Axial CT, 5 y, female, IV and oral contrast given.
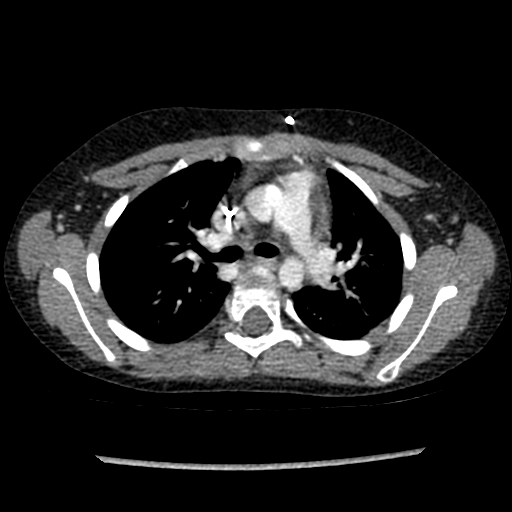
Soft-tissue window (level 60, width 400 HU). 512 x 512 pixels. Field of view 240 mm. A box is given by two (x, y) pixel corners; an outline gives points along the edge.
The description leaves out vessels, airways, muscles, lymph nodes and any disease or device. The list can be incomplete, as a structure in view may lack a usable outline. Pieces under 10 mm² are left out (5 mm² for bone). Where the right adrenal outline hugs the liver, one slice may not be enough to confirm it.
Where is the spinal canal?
Outline (256, 307) (261, 308) (265, 312) (269, 319) (268, 324) (259, 333) (249, 334) (246, 333) (243, 329) (243, 319) (248, 310).
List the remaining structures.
- Right breast: outline (166, 108) (207, 110) (216, 119) (215, 130) (204, 136) (172, 140) (147, 147) (86, 175) (78, 175) (71, 170) (70, 156) (105, 128) (139, 114); 10.7 cm²
- Right lung: outline (231, 158) (236, 161) (231, 179) (206, 223) (196, 226) (188, 218) (184, 229) (188, 235) (186, 241) (176, 237) (155, 246) (158, 249) (178, 246) (179, 250) (168, 264) (186, 260) (191, 263) (189, 271) (192, 275) (201, 266) (210, 264) (215, 269) (213, 279) (229, 287) (213, 315) (187, 336) (172, 341) (153, 339) (129, 325) (106, 297) (100, 275) (104, 245) (124, 211) (145, 192) (200, 162) (217, 164) with a hole (160, 287) (164, 291) (162, 300) (152, 308) (149, 302) with a hole (178, 297) (184, 302) (180, 311) (172, 316); (195, 245)-(240, 261); 32.4 cm²
- Esophagus: (238, 256)-(276, 266)
- Left lung: outline (331, 170) (347, 179) (369, 202) (397, 237) (401, 250) (397, 301) (385, 316) (373, 318) (365, 331) (356, 335) (332, 336) (314, 330) (298, 314) (294, 298) (304, 288) (318, 293) (338, 292) (346, 300) (353, 300) (366, 317) (373, 317) (356, 291) (359, 287) (349, 282) (348, 273) (357, 266) (369, 268) (365, 258) (374, 254) (363, 251) (364, 238) (360, 234) (347, 257) (340, 255) (345, 247) (338, 237) (334, 237) (336, 207) (328, 179); 18.0 cm²
- Left breast: outline (326, 109) (359, 112) (405, 132) (428, 150) (434, 164) (432, 172) (421, 176) (366, 147) (320, 137) (307, 127) (303, 116) (307, 111); 8.9 cm²
- Bones: outline (55, 268) (61, 268) (65, 270) (69, 275) (72, 281) (74, 291) (89, 324) (100, 341) (113, 354) (113, 360) (110, 361) (107, 359) (103, 350) (88, 331) (70, 292) (63, 284) (53, 276) (53, 271); (86, 254)-(99, 290); (105, 196)-(127, 225); outline (111, 320) (118, 322) (137, 334) (144, 341) (147, 349) (138, 350) (123, 341) (109, 326) (109, 322); (171, 160)-(186, 171); outline (259, 265) (265, 266) (273, 276) (268, 289) (274, 295) (270, 299) (279, 303) (279, 326) (283, 330) (291, 331) (297, 335) (301, 339) (301, 343) (297, 345) (290, 339) (284, 339) (254, 356) (229, 341) (225, 335) (226, 333) (231, 333) (244, 338) (255, 339) (263, 335) (267, 336) (274, 329) (274, 323) (258, 304) (249, 307) (240, 320) (236, 320) (229, 311) (237, 287) (246, 291) (255, 286) (250, 285) (246, 277) (250, 270); (250, 143)-(257, 149); (284, 299)-(298, 320); outline (328, 339) (342, 341) (364, 341) (367, 344) (368, 348) (363, 353) (357, 355) (342, 354) (334, 350) (326, 341); outline (333, 163) (337, 163) (351, 170) (359, 176) (370, 188) (377, 200) (374, 202) (370, 199) (353, 181) (341, 172); outline (449, 285) (453, 285) (457, 289) (456, 294) (444, 300) (436, 308) (423, 334) (399, 364) (399, 368) (396, 375) (386, 381) (379, 379) (377, 376) (380, 371) (396, 360) (407, 350) (415, 340) (422, 329) (425, 321) (428, 318) (435, 297) (440, 288); (388, 295)-(412, 332); (400, 234)-(416, 267)
- Skin surface: outline (172, 106) (349, 109) (379, 117) (412, 135) (477, 192) (510, 249) (510, 301) (491, 338) (472, 357) (429, 382) (393, 393) (357, 398) (245, 391) (152, 393) (91, 377) (64, 363) (38, 340) (12, 303) (1, 282) (1, 251) (24, 201) (54, 166) (118, 120) (145, 110)